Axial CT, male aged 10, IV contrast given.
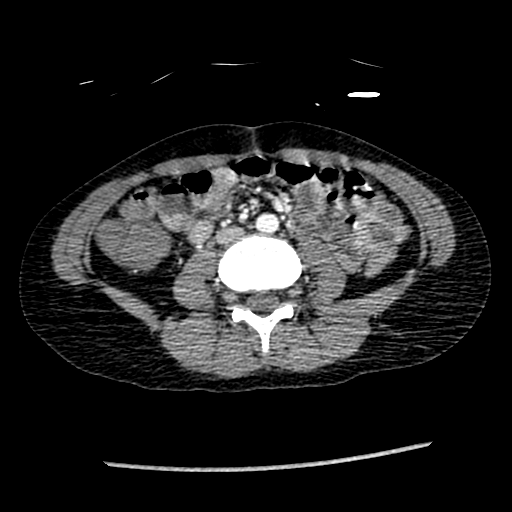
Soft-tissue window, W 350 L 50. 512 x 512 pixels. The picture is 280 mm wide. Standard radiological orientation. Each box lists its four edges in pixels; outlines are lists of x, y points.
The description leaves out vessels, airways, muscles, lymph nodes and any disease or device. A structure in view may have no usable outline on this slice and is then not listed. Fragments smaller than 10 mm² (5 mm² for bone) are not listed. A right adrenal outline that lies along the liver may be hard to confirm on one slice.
Outlined structures:
| Label | Position |
|---|---|
| Large intestine | outline (145, 186) (154, 190) (157, 219) (171, 236) (173, 244) (156, 266) (146, 271) (133, 272) (112, 262) (96, 243) (94, 233) (102, 220) (118, 217) (125, 199) (135, 190); outline (387, 248) (392, 248) (397, 251) (396, 258) (377, 276) (367, 277) (364, 274) (364, 263) (368, 255) (374, 250); about 14.9 cm² on this slice |
| Small intestine | outline (246, 154) (359, 170) (376, 181) (385, 196) (405, 216) (412, 230) (410, 235) (401, 244) (371, 249) (358, 271) (349, 273) (321, 238) (297, 240) (292, 235) (293, 202) (290, 193) (264, 182) (235, 186) (223, 203) (222, 216) (209, 237) (198, 245) (189, 244) (160, 219) (153, 185) (156, 179) (218, 166); about 44.8 cm² on this slice |
| Skeleton | outline (252, 237) (281, 239) (292, 248) (302, 267) (300, 274) (291, 284) (262, 290) (236, 290) (222, 281) (219, 270) (224, 254) (238, 242); outline (288, 304) (291, 305) (293, 309) (293, 314) (291, 317) (281, 318) (273, 326) (269, 334) (268, 346) (265, 350) (263, 348) (262, 340) (259, 333) (246, 320) (242, 319) (235, 322) (231, 316) (234, 308) (240, 308) (244, 310) (247, 309) (253, 314) (261, 318) (265, 318) (276, 309) |
| Outer skin contour | outline (287, 121) (327, 126) (372, 143) (442, 180) (469, 204) (487, 241) (491, 280) (481, 313) (453, 346) (417, 365) (371, 373) (335, 385) (216, 393) (147, 389) (88, 373) (59, 356) (33, 331) (20, 302) (20, 266) (32, 231) (56, 203) (120, 160) (177, 132) (210, 124) (258, 125) |